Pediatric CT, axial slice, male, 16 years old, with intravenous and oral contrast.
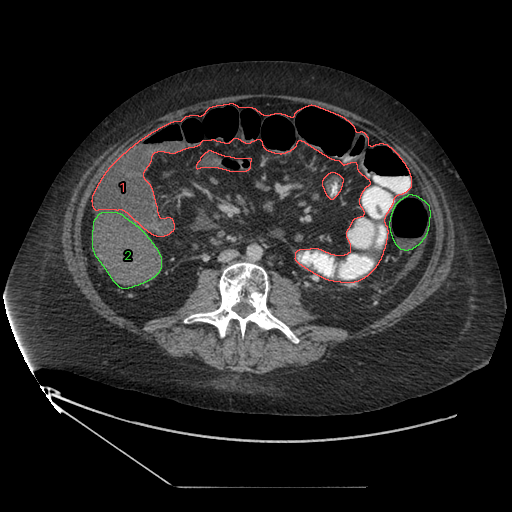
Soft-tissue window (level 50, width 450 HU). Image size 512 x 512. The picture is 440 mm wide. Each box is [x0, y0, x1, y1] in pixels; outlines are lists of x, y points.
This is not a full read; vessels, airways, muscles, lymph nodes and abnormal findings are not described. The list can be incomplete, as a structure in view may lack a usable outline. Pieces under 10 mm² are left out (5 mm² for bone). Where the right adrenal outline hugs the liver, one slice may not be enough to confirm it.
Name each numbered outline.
1: small intestine
2: large intestine
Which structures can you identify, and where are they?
- Small intestine: outline 229,103 255,108 264,115 281,113 291,117 297,110 315,105 344,117 357,132 366,134 369,145 387,144 399,155 409,170 411,187 394,198 385,216 388,230 385,248 378,264 367,276 354,282 328,280 294,258 299,249 318,248 335,255 349,252 346,231 354,218 363,215 359,198 370,183 358,171 355,162 343,165 300,140 293,149 281,154 266,150 259,139 245,143 237,138 229,143 203,140 197,146 175,153 155,152 143,176 152,188 159,216 173,220 173,231 164,236 151,234 121,209 93,208 92,195 101,178 135,143 170,122 180,121 189,115 200,116 209,107; [196, 150, 251, 171]; [322, 172, 343, 199]; about 142.2 cm² on this slice
- Large intestine: outline 101,212 120,213 147,235 161,256 161,268 154,277 128,288 121,288 112,280 92,248 93,221; [389, 194, 430, 250]; about 41.4 cm² on this slice
- Skeleton: outline 244,262 253,263 266,273 268,282 266,307 275,318 289,328 299,340 297,343 280,329 276,327 266,329 251,320 246,322 243,336 239,328 239,321 232,318 222,337 218,328 211,323 192,321 192,317 188,323 184,322 192,314 212,312 218,309 221,303 219,283 223,271 233,264 with a hole 243,299 249,301 256,311 249,315 238,315 232,307
- Outer skin contour: outline 247,60 304,62 356,76 400,102 435,138 473,201 503,285 503,319 489,359 480,369 435,393 376,411 306,417 199,409 170,399 111,387 64,371 33,371 29,367 14,337 2,295 28,229 61,168 81,142 115,108 144,88 191,68